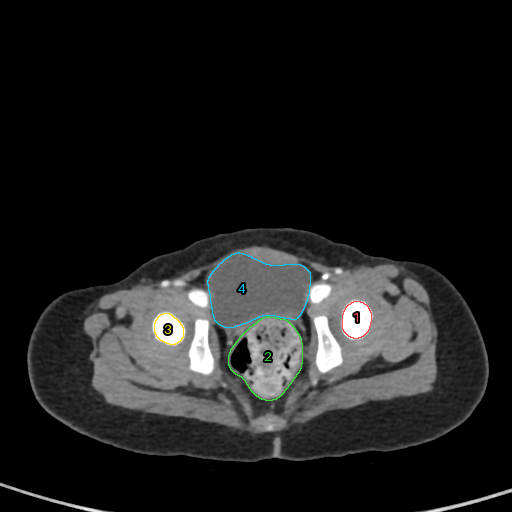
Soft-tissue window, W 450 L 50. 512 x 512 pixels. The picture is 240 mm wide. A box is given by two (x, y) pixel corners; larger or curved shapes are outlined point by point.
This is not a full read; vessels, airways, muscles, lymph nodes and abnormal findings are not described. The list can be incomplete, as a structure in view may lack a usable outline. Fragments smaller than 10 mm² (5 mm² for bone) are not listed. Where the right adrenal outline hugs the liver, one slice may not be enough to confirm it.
Transverse CT slice, 3-year-old boy, with contrast.
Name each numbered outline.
1: left femoral head
2: rectum
3: right femoral head
4: urinary bladder
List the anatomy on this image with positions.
- Urinary bladder: outline (237, 252) (271, 265) (300, 264) (310, 272) (307, 301) (296, 319) (263, 315) (234, 327) (224, 327) (214, 320) (208, 277) (219, 263)
- Rectum: outline (267, 316) (285, 319) (291, 323) (302, 343) (302, 363) (299, 372) (284, 392) (272, 400) (256, 396) (228, 365) (228, 355) (235, 342) (250, 326)
- Right femoral head: (154, 313)-(183, 344)
- Left femoral head: (342, 301)-(371, 338)
- Other bones: (189, 291)-(207, 306); (189, 319)-(213, 373); (310, 285)-(330, 303); (314, 316)-(342, 371)
- Outer skin contour: outline (249, 228) (305, 230) (370, 254) (424, 264) (442, 274) (468, 305) (486, 350) (487, 382) (473, 411) (444, 435) (404, 449) (312, 461) (228, 463) (145, 455) (119, 449) (74, 431) (40, 404) (30, 383) (27, 351) (38, 318) (53, 300) (72, 290) (116, 281) (144, 263) (198, 240)